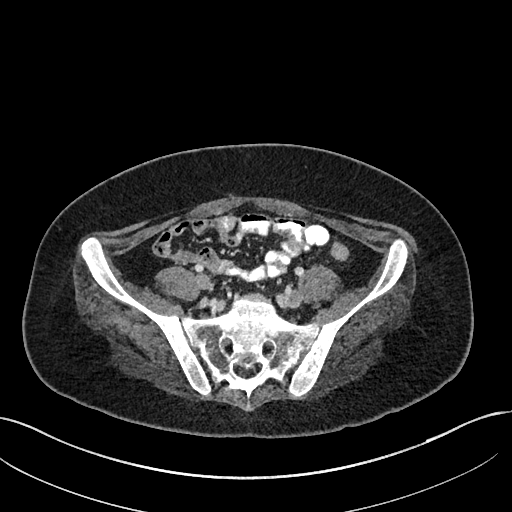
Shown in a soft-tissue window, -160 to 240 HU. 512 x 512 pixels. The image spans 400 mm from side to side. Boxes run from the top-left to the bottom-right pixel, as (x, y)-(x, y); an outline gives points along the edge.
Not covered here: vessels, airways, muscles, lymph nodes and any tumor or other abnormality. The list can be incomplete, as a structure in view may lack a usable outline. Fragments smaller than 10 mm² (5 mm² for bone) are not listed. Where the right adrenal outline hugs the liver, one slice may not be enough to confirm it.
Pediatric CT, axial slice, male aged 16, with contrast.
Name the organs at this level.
Small intestine and large intestine.
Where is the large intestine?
At (330, 241)-(348, 261).
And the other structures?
- Small intestine: outline (245, 212) (299, 218) (308, 225) (318, 224) (328, 231) (329, 240) (320, 246) (313, 245) (307, 253) (302, 252) (293, 257) (285, 273) (257, 281) (246, 281) (235, 274) (214, 274) (200, 263) (178, 261) (158, 256) (152, 251) (152, 245) (159, 235) (184, 219) (240, 216) with a hole (188, 227) (199, 236) (213, 227) (220, 234) (221, 241) (231, 247) (238, 246) (248, 232) (264, 236) (277, 233) (282, 237) (281, 248) (269, 250) (264, 256) (264, 263) (251, 270) (237, 266) (230, 259) (220, 258) (210, 246) (203, 247) (197, 253) (183, 249) (172, 253) (171, 238) (180, 235)
- Skeleton: outline (89, 238) (93, 238) (98, 242) (110, 271) (128, 295) (156, 314) (177, 317) (187, 344) (207, 380) (209, 386) (207, 393) (201, 393) (191, 385) (170, 343) (157, 323) (135, 306) (112, 295) (96, 281) (82, 255) (82, 244); outline (397, 240) (406, 249) (399, 277) (389, 289) (363, 304) (339, 327) (315, 381) (300, 395) (291, 392) (290, 385) (309, 349) (298, 354) (281, 379) (267, 377) (248, 396) (244, 389) (231, 388) (225, 378) (218, 381) (201, 349) (192, 344) (182, 324) (186, 318) (202, 320) (225, 315) (237, 300) (248, 300) (271, 305) (279, 318) (291, 324) (314, 325) (318, 334) (322, 326) (343, 317) (369, 295) (383, 273) (391, 246) with a hole (227, 337) (234, 343) (234, 351) (230, 355) (222, 354) (218, 346) with a hole (266, 340) (273, 340) (277, 348) (273, 355) (264, 357) (261, 346) with a hole (256, 361) (262, 363) (262, 370) (253, 378) (242, 379) (231, 370) (235, 362) (247, 371)
- Outer skin contour: outline (233, 144) (297, 144) (336, 152) (404, 182) (439, 211) (463, 251) (473, 305) (471, 344) (461, 368) (452, 379) (426, 399) (366, 425) (313, 437) (261, 439) (188, 435) (131, 423) (61, 395) (38, 376) (24, 346) (22, 316) (38, 248) (56, 217) (91, 188) (133, 166) (185, 150)